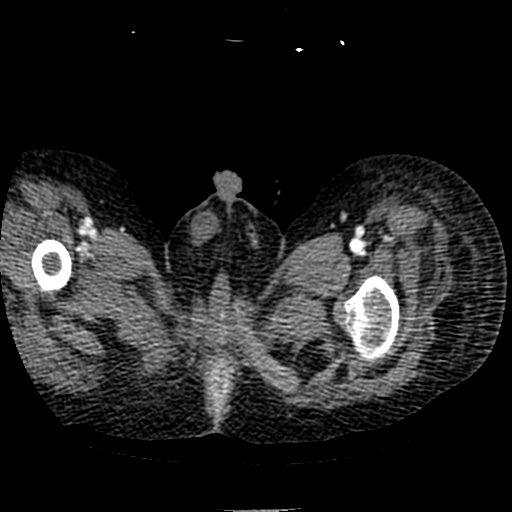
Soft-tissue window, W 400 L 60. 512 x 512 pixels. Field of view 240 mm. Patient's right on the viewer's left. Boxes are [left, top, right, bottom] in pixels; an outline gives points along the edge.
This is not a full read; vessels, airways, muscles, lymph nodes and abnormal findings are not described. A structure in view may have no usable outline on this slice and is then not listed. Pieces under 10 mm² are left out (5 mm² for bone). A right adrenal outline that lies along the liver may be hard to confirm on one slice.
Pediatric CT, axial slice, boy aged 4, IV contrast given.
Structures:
[{"structure": "gonad (testis)", "location": ["outline 206,209 212,211 217,216 218,229 209,238 204,241 196,243 192,240 190,234 190,221 195,213"], "area": "1.7 cm²"},
{"structure": "rectum", "location": ["outline 215,360 225,361 229,369 229,375 227,380 223,384 218,386 212,385 208,380 208,369 211,363"], "area": "1.1 cm²"},
{"structure": "bones", "location": ["outline 46,240 54,240 59,242 65,248 70,257 70,273 67,280 60,287 52,289 43,289 36,277 32,264 34,251 42,242", "outline 370,278 379,278 388,287 397,302 399,316 395,335 388,348 376,357 367,359 356,348 350,331 354,324 355,312 353,310 347,311 345,304"]},
{"structure": "skin surface", "location": ["outline 39,149 78,152 109,165 127,182 145,215 163,227 172,225 201,201 223,174 234,176 245,195 258,208 274,219 286,222 298,216 332,176 360,159 400,153 438,162 461,176 478,194 497,227 510,265 510,294 495,342 474,373 414,413 378,429 322,441 259,444 219,435 135,440 69,423 55,413 32,379 1,302 1,208 18,164 25,155"]}]